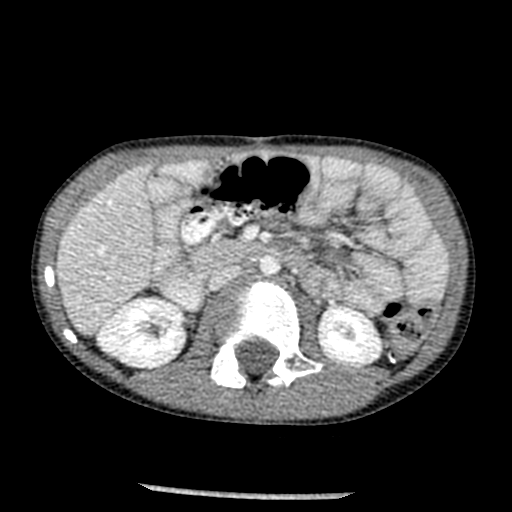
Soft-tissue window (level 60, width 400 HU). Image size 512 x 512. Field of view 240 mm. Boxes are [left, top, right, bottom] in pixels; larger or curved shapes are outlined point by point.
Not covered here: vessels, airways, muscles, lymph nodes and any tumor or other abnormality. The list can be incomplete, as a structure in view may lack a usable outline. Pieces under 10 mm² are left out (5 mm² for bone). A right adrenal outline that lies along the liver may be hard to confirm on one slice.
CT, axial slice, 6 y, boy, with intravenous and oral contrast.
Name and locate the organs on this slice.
- Liver: outline 143,162 152,163 144,182 153,219 149,280 113,309 92,333 82,334 72,323 61,298 57,278 58,244 69,221 93,193 119,173; 25.1 cm²
- Right kidney: outline 141,296 162,298 182,312 186,334 184,345 170,362 159,367 138,368 128,365 103,352 97,344 96,335 102,323 121,306; 11.0 cm²
- Small intestine: outline 225,157 228,158 226,163 203,185 183,211 177,225 178,239 182,248 153,281 156,223 147,187 149,176 157,167 166,163; outline 302,153 381,164 399,170 411,180 447,255 448,278 439,299 415,300 393,296 372,314 340,299 317,303 308,296 300,286 300,279 309,273 314,262 349,281 362,275 349,253 354,249 367,249 357,234 372,219 367,214 355,212 353,201 321,226 308,225 294,214 313,178 313,170 300,156; 42.7 cm²
- Duodenum: outline 188,250 198,257 207,260 232,260 210,271 205,287 203,305 195,313 188,311 163,296 157,290 157,281 162,274; outline 265,244 278,244 289,246 303,254 307,258 307,271 305,274 302,275 300,269 295,264 278,259 273,256 268,250 264,248; 6.7 cm²
- Large intestine: outline 249,152 263,159 275,155 292,156 308,167 309,183 293,211 256,217 233,230 216,229 202,241 187,246 180,234 186,212 225,167; outline 404,298 416,303 437,302 439,312 432,329 422,343 409,359 402,361 396,359 388,350 386,329 380,314 388,302; 21.0 cm²
- Pancreas: [193, 238, 263, 259]; 2.4 cm²
- Spinal canal: [236, 337, 279, 371]
- Left kidney: outline 335,304 351,307 364,314 371,321 382,342 381,354 375,361 361,366 344,365 333,361 323,352 318,341 318,324 323,312; 6.9 cm²
- Bones: [44, 266, 54, 286]; [64, 329, 76, 342]; outline 259,281 279,286 291,298 298,320 298,349 308,360 322,364 321,368 317,372 296,377 288,385 269,383 268,380 277,376 272,368 280,352 267,339 254,334 235,343 233,348 237,371 245,380 243,386 218,384 211,377 214,359 226,339 240,329 243,315 240,310 244,303 240,298 244,298 249,290 247,289
- Skin surface: outline 188,134 342,136 392,146 431,164 447,181 461,206 475,260 475,288 469,323 458,348 445,366 420,388 380,411 353,421 315,427 242,425 170,415 124,399 76,369 48,335 33,298 31,257 42,212 61,184 101,150 131,139